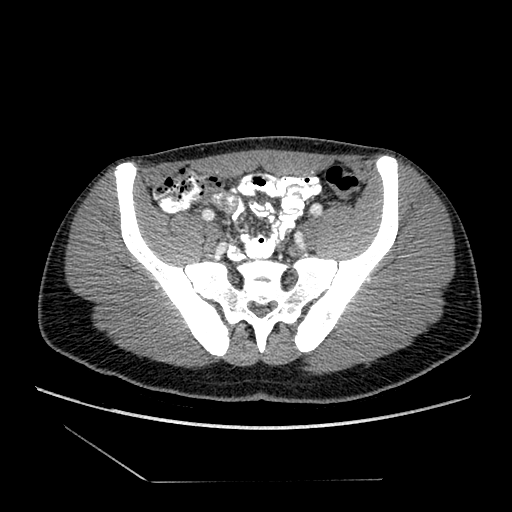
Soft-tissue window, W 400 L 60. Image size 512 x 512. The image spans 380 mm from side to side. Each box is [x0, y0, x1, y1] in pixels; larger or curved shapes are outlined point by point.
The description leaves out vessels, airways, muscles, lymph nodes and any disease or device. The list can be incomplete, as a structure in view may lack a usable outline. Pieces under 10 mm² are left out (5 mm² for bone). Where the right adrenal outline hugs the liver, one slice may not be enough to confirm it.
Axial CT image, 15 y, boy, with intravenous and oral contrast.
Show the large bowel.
At [152, 166, 224, 212]; [325, 163, 361, 200].
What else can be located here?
Small bowel: outline 253,172 275,176 316,176 321,188 306,204 280,252 258,259 231,260 227,255 230,241 242,233 265,234 270,229 265,219 255,215 230,222 214,207 229,185
Bone: outline 382,156 392,157 397,164 398,229 394,242 365,277 335,325 316,347 307,352 298,349 294,338 298,326 311,306 325,293 324,290 302,306 294,322 277,321 266,337 262,352 249,322 241,319 231,324 219,302 203,297 215,309 228,331 228,348 222,356 217,356 194,337 159,281 130,252 121,236 114,172 117,166 129,162 136,169 132,186 136,222 142,238 155,256 182,269 204,261 224,266 230,285 238,291 244,288 245,279 239,266 264,259 277,262 286,266 279,286 284,292 289,292 298,281 294,266 303,257 333,259 339,263 358,256 371,244 381,223 383,184 376,162 with a hole 251,299 259,303 275,300 277,307 259,318 246,307
Body surface (skin): outline 252,136 305,136 384,148 404,156 424,171 452,204 471,248 481,301 481,323 473,342 450,360 400,387 360,401 328,404 212,401 150,391 86,369 53,350 43,338 38,323 40,283 54,236 87,185 107,166 123,158